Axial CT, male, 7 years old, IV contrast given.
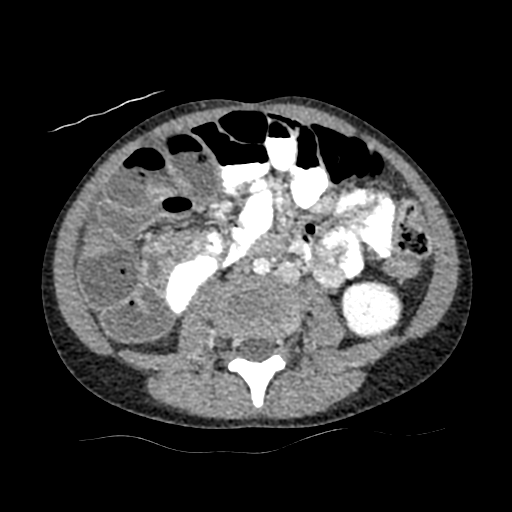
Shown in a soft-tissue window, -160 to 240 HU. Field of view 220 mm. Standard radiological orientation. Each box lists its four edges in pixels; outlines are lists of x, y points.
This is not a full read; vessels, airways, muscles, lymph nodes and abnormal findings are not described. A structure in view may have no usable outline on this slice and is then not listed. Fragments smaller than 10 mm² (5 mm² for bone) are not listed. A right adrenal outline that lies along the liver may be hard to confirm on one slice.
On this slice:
Large intestine at outline (176, 131) (194, 135) (208, 149) (219, 169) (219, 189) (212, 200) (189, 217) (157, 219) (133, 236) (137, 262) (141, 266) (146, 261) (148, 263) (151, 277) (173, 312) (174, 325) (167, 334) (150, 341) (115, 341) (104, 330) (76, 277) (75, 259) (80, 235) (94, 201) (117, 165) (146, 142); outline (309, 122) (331, 127) (358, 138) (377, 149) (387, 163) (385, 174) (378, 179) (351, 178) (339, 185) (331, 185) (319, 156) (316, 135); outline (409, 197) (416, 199) (423, 209) (431, 232) (432, 253) (418, 274) (410, 278) (397, 279) (389, 276) (384, 271) (383, 263) (394, 252) (393, 231) (397, 207). Small intestine: outline (232, 109) (263, 110) (301, 120) (313, 135) (317, 157) (331, 188) (359, 184) (384, 190) (393, 209) (391, 254) (366, 265) (349, 284) (338, 290) (320, 284) (305, 260) (296, 253) (251, 257) (208, 277) (183, 312) (176, 315) (152, 274) (150, 261) (146, 258) (142, 263) (141, 248) (151, 238) (167, 231) (218, 231) (221, 228) (209, 215) (220, 205) (216, 198) (222, 186) (221, 168) (207, 144) (188, 129). Left kidney: outline (364, 281) (377, 281) (389, 286) (401, 302) (401, 312) (396, 323) (388, 332) (380, 336) (365, 337) (357, 334) (344, 317) (342, 309) (344, 293) (351, 285). The skeleton is at outline (273, 355) (278, 355) (285, 364) (281, 369) (276, 370) (273, 373) (265, 387) (262, 404) (257, 407) (253, 403) (251, 390) (247, 382) (238, 372) (230, 370) (228, 368) (228, 364) (236, 358) (242, 358) (251, 362) (261, 363). Outer skin contour at outline (293, 97) (329, 104) (378, 131) (423, 170) (445, 199) (463, 233) (471, 265) (469, 312) (456, 346) (434, 373) (409, 391) (347, 419) (314, 427) (187, 427) (143, 417) (100, 398) (65, 365) (52, 341) (44, 314) (42, 265) (52, 228) (66, 201) (102, 154) (137, 125) (159, 112) (199, 101) (219, 101) (249, 110) (274, 100).